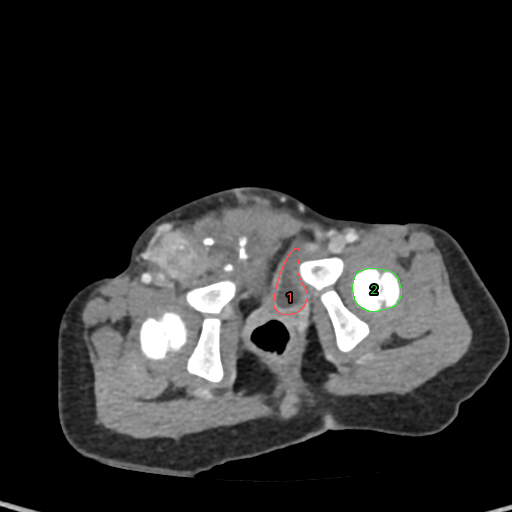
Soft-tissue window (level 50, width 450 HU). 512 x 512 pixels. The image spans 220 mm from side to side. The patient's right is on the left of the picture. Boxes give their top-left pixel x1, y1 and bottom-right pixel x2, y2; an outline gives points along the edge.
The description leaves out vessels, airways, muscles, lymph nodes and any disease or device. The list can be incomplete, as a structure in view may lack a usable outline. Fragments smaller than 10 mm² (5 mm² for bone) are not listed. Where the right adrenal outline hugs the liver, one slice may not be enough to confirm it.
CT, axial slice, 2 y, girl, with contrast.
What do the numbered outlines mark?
1: urinary bladder
2: left femoral head
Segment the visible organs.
Right femoral head: x1=140 y1=311 x2=188 y2=360
Rectum: x1=244 y1=315 x2=297 y2=361
Urinary bladder: x1=273 y1=248 x2=307 y2=314
Left femoral head: x1=352 y1=268 x2=401 y2=311
Other bones: x1=187 y1=283 x2=232 y2=313; x1=187 y1=318 x2=223 y2=382; x1=300 y1=258 x2=343 y2=289; outline [331, 290, 336, 293, 343, 306, 364, 322, 369, 330, 368, 333, 348, 351, 342, 351, 338, 347, 334, 326, 328, 310, 321, 299, 323, 294]
Skin surface: outline [240, 187, 275, 190, 335, 218, 421, 223, 444, 231, 464, 251, 510, 323, 510, 353, 448, 424, 426, 435, 333, 431, 188, 476, 133, 471, 85, 457, 67, 439, 58, 410, 58, 335, 66, 308, 85, 287, 120, 270, 141, 234, 161, 216, 198, 198]